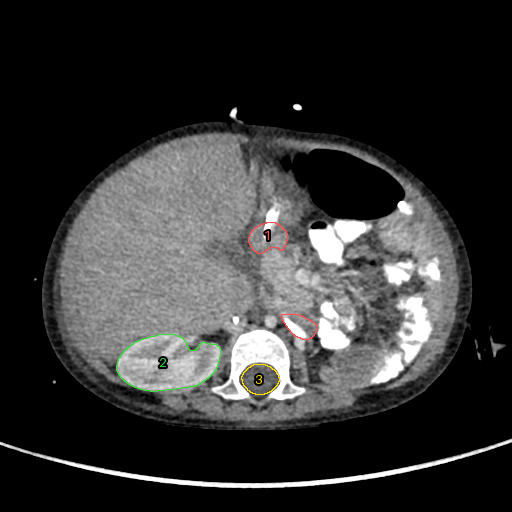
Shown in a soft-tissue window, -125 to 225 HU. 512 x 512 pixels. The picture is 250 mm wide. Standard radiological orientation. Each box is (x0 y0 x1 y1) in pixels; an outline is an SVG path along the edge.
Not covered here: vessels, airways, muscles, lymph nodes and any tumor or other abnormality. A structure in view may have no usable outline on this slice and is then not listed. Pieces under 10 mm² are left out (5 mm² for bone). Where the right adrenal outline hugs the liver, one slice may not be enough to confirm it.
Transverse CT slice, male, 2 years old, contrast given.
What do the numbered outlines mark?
1: duodenum
2: right kidney
3: spinal canal
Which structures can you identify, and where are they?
- Liver: outline M218 142H234L240 147L255 193V209L237 235L212 245L206 253L212 261L229 266L245 277L253 291V305L231 314L218 331L153 333L132 341L112 363L106 362L86 337L76 304V257L86 224L108 193L138 169L172 151Z
- Right kidney: outline M158 334L180 336L190 350H194L201 342L216 344L220 348L216 369L201 383L189 387L150 391L128 384L116 370L118 358L134 342Z
- Gallbladder: (227 240 243 252)
- Spinal canal: (241 364 279 394)
- Duodenum: (248 222 287 253); (281 314 317 339)
- Stomach: (261 174 296 224)
- Pancreas: (261 244 313 313)
- Large intestine: outline M317 147L341 149L384 168L404 187L405 198L390 215L376 220L333 219L326 216L277 164L278 158L287 151Z; (320 345 383 387); (363 252 380 277); (381 306 397 322)
- Small intestine: (307 219 373 267); (317 294 357 350); outline M402 201L415 207L431 234L439 262L442 305L431 334L407 367L393 379L369 386L383 366L386 342L401 321L395 303L402 287L388 284L385 280L383 267L389 257L378 238L376 226L393 215Z
- Bones: outline M254 330H265L275 335L283 343L289 361L287 370L289 381L294 386L303 388L302 392L283 399L270 397V394L279 385L280 377L277 370L265 361L249 363L239 374L238 381L247 392V397L234 399L212 390L230 379L232 349L238 338Z
- Skin surface: outline M210 120L285 126L361 140L408 168L441 201L451 215L467 252L471 271V306L461 345L441 374L424 391L382 413L338 425L261 431L200 429L167 425L127 413L89 391L60 362L44 326L42 275L52 239L68 207L103 168L127 150L172 128Z